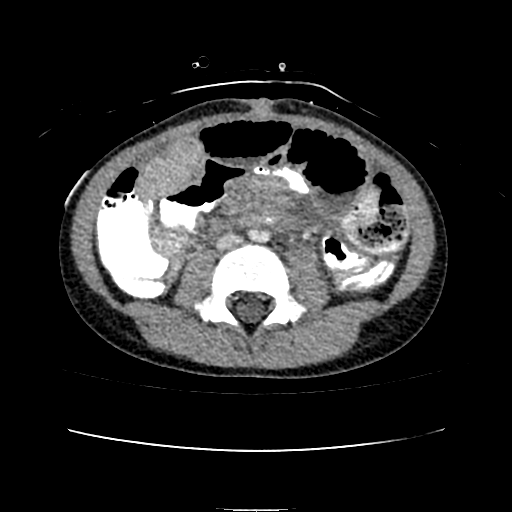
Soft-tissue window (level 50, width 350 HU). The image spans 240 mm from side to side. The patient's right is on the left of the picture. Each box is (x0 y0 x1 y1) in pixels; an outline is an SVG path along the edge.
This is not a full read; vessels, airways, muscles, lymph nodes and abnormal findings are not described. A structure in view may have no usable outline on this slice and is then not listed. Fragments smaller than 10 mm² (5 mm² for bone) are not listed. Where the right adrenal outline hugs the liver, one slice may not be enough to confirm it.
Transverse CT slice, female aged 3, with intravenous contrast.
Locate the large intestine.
Outline M130 165L139 169L137 190L140 198L153 202L148 219L151 246L169 261L162 278L165 288L153 298L137 297L119 287L102 263L97 247L96 219L102 195L114 177Z; outline M377 170L392 176L403 198L408 215L407 240L384 282L364 292L341 291L324 263L321 241L326 234L342 236L340 218L359 200L370 175Z; 29.1 cm².
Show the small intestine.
Outline M234 118H276L340 134L365 155L369 167L367 181L353 204L330 224L314 223L305 229L289 232H276L266 226L222 232L206 225L195 227L189 234L183 263L174 269L170 259L153 245L150 221L156 203L151 198L142 197L139 189L142 173L136 158L197 128Z; 49.6 cm².
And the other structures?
- Bones: outline M248 246L272 252L281 263L287 276L289 286L287 293L303 308L295 320L265 324V320L276 306L275 298L264 291L246 289L235 290L225 298V306L236 321L235 324L206 320L202 317L196 306L212 296V279L220 261L230 252Z
- Skin surface: outline M263 96L297 98L333 110L386 142L418 171L437 202L447 242L445 278L431 315L407 343L389 355L350 371L309 379L197 375L149 363L118 349L82 319L64 285L59 261V236L71 190L88 169L115 147L189 106L221 97Z